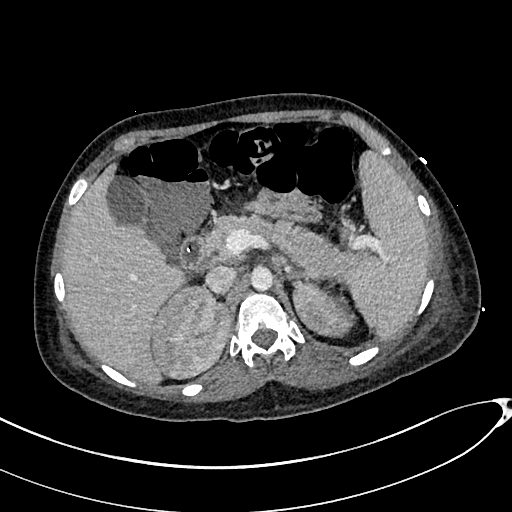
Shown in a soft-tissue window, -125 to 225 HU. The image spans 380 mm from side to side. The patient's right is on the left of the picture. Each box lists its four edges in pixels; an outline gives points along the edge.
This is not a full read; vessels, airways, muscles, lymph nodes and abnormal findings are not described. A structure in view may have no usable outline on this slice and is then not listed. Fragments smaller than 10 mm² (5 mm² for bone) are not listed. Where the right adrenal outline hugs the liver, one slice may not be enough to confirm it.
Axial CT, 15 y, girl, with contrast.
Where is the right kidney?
Outline (189, 285) (205, 288) (217, 302) (224, 304) (229, 310) (231, 322) (218, 359) (197, 375) (177, 379) (164, 374) (155, 362) (152, 327) (157, 313) (167, 300); area 31.3 cm².
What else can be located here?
- Liver: outline (113, 164) (117, 165) (102, 191) (102, 207) (110, 227) (121, 233) (143, 232) (167, 262) (181, 270) (187, 279) (162, 302) (151, 320) (149, 349) (161, 377) (157, 383) (138, 383) (90, 354) (66, 314) (65, 285) (60, 267) (64, 230) (83, 195); area 79.9 cm²
- Gallbladder: left=104, top=175, right=149, bottom=231; area 11.4 cm²
- Large bowel: outline (172, 137) (186, 137) (196, 142) (211, 181) (213, 205) (199, 228) (185, 235) (170, 256) (161, 248) (150, 226) (151, 205) (146, 191) (120, 167) (120, 162) (124, 154) (135, 146); outline (290, 121) (335, 124) (352, 135) (356, 185) (340, 204) (329, 206) (296, 190) (282, 193) (251, 181) (238, 180) (214, 165) (208, 156) (208, 141) (221, 128) (247, 128); area 89.4 cm²
- Duodenum: left=179, top=234, right=204, bottom=271; area 4.4 cm²
- Pancreas: outline (239, 213) (271, 216) (299, 224) (328, 239) (338, 248) (339, 229) (346, 227) (350, 230) (347, 248) (368, 253) (354, 265) (347, 287) (338, 289) (309, 276) (262, 235) (248, 229) (235, 229) (227, 235) (225, 245) (228, 250) (245, 259) (239, 263) (219, 263) (200, 272) (205, 260) (205, 236) (210, 224) (217, 216); area 31.7 cm²
- Small bowel: left=243, top=189, right=323, bottom=224; area 9.9 cm²
- Vertebral canal: left=254, top=329, right=275, bottom=347
- Left kidney: left=292, top=282, right=356, bottom=338; area 13.7 cm²
- Spleen: outline (365, 150) (385, 159) (406, 183) (427, 235) (426, 274) (419, 305) (404, 329) (391, 340) (377, 336) (368, 327) (350, 288) (351, 275) (363, 258) (382, 257) (380, 240) (371, 230) (364, 212) (358, 160); area 53.7 cm²
- Bone: left=54, top=274, right=64, bottom=300; left=69, top=180, right=86, bottom=204; outline (104, 365) (118, 372) (127, 380) (132, 382) (134, 385) (126, 385) (110, 377) (102, 368) (102, 366); left=183, top=384, right=201, bottom=395; outline (256, 294) (273, 298) (284, 312) (286, 323) (288, 325) (292, 321) (303, 337) (304, 340) (299, 342) (289, 334) (287, 336) (294, 346) (294, 352) (288, 359) (285, 358) (284, 352) (279, 348) (265, 354) (255, 352) (251, 356) (252, 365) (250, 366) (246, 363) (241, 348) (233, 355) (230, 353) (232, 336) (238, 337) (240, 307) (248, 297) with a hole (270, 327) (278, 333) (278, 336) (266, 351) (251, 340) (251, 335) (256, 329) (264, 330); outline (371, 348) (377, 348) (377, 352) (367, 361) (357, 365) (354, 365) (350, 362) (351, 358); left=418, top=196, right=430, bottom=215; outline (429, 281) (433, 282) (433, 289) (429, 300) (419, 313) (418, 311) (422, 302) (423, 293)
- Body surface (skin): outline (291, 92) (332, 96) (363, 108) (424, 161) (453, 206) (475, 259) (481, 310) (469, 335) (450, 355) (414, 373) (333, 407) (283, 419) (161, 421) (116, 411) (65, 386) (44, 363) (36, 342) (34, 273) (46, 216) (80, 154) (103, 131) (137, 114)